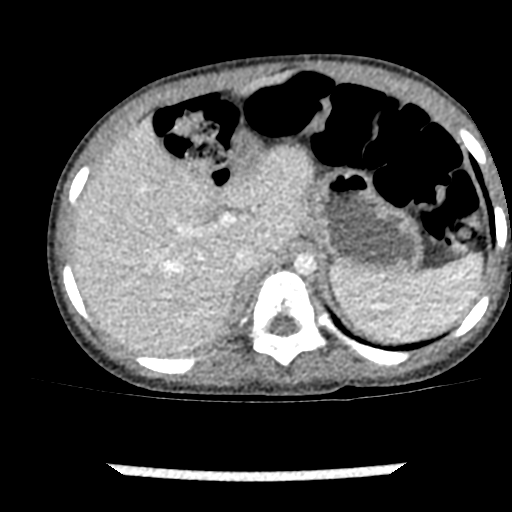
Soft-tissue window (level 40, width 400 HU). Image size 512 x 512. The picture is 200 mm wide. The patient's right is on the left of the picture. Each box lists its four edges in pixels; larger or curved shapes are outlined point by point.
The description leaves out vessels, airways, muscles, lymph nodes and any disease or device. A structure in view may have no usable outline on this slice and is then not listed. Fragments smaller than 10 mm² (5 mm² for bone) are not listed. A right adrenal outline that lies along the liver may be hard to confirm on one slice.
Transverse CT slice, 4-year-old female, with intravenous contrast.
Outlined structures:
The spinal canal is at left=271, top=313, right=295, bottom=336. Liver at outline (146, 118) (155, 141) (172, 159) (220, 190) (254, 171) (264, 156) (277, 146) (299, 148) (313, 170) (309, 185) (288, 210) (298, 228) (297, 233) (236, 284) (225, 321) (208, 343) (173, 355) (146, 353) (115, 338) (88, 305) (74, 258) (76, 220) (88, 184) (115, 145); outline (287, 70) (291, 71) (283, 79) (263, 83) (244, 94) (239, 93) (239, 90) (249, 82) (278, 74); about 53.5 cm² on this slice. Spleen at outline (473, 251) (481, 254) (482, 269) (470, 303) (448, 326) (416, 339) (386, 340) (363, 331) (345, 313) (330, 278) (332, 265) (375, 275) (398, 276) (437, 267); about 13.4 cm² on this slice. Stomach: outline (242, 128) (249, 130) (257, 135) (261, 139) (262, 145) (259, 151) (252, 159) (245, 163) (238, 163) (234, 160) (234, 150) (238, 133); outline (344, 169) (362, 174) (380, 200) (415, 223) (422, 251) (414, 266) (399, 272) (372, 272) (348, 266) (330, 254) (316, 213) (315, 189) (322, 177); about 13.0 cm² on this slice. Pancreas at left=291, top=202, right=318, bottom=238. The large intestine is at outline (302, 68) (342, 81) (373, 86) (412, 100) (453, 134) (461, 146) (465, 166) (479, 197) (482, 232) (474, 247) (457, 251) (439, 244) (409, 212) (377, 195) (365, 174) (354, 168) (327, 166) (296, 142) (266, 137) (247, 126) (239, 127) (233, 139) (230, 176) (224, 185) (217, 186) (171, 155) (152, 130) (150, 115) (160, 106) (213, 91) (221, 91) (238, 100) (257, 88) (282, 82); about 41.5 cm² on this slice. Skeleton at left=63, top=266, right=87, bottom=317; left=69, top=167, right=88, bottom=203; outline (140, 357) (152, 357) (162, 359) (193, 358) (194, 360) (192, 365) (182, 373) (164, 373) (155, 371) (142, 365) (137, 360); outline (282, 271) (295, 274) (304, 283) (313, 309) (315, 326) (324, 341) (322, 345) (313, 349) (299, 352) (285, 365) (253, 347) (254, 308) (260, 290) (268, 277) with a hole (277, 312) (289, 312) (301, 324) (301, 329) (287, 337) (266, 333) (263, 328); outline (323, 314) (326, 314) (329, 321) (343, 337) (364, 346) (368, 346) (387, 352) (397, 352) (406, 354) (406, 358) (396, 364) (390, 365) (379, 364) (368, 359) (360, 354) (349, 343) (347, 343) (343, 338) (331, 330) (325, 324) (321, 324) (318, 321) (318, 319); left=455, top=296, right=488, bottom=335; left=460, top=130, right=485, bottom=163; left=495, top=207, right=506, bottom=247. Outer skin contour: outline (316, 54) (361, 56) (403, 66) (432, 81) (463, 109) (481, 140) (499, 192) (510, 207) (510, 211) (506, 211) (511, 239) (507, 298) (510, 303) (486, 337) (458, 364) (440, 375) (407, 385) (292, 397) (189, 395) (143, 389) (114, 376) (91, 358) (71, 334) (56, 303) (49, 277) (49, 215) (58, 180) (74, 149) (92, 126) (120, 101) (166, 76) (234, 59).